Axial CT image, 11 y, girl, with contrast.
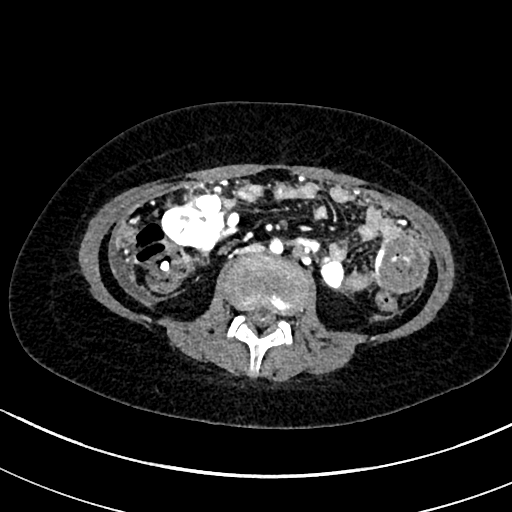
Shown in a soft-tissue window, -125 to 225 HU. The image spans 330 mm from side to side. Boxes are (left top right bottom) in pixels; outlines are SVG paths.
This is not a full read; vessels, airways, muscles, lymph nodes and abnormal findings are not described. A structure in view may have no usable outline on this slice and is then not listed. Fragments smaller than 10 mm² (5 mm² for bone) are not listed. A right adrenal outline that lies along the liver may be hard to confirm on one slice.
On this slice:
Large intestine at outline M152 222L161 227L169 241L182 250L192 263L189 276L185 282L166 293H159L149 288L145 280L146 268L133 259L134 234L137 230Z; (374 290 397 311); 13.2 cm². Small intestine at outline M245 184L262 185L263 196L252 202L237 200L232 210L239 214L240 220L237 226L240 229L220 240L210 252L202 254L190 246H179L170 240L162 228V215L168 208L208 192L230 198Z; (273 182 319 199); outline M371 204L382 211L384 218H392L426 253L429 268L419 287L397 293L373 281L357 291L336 292L324 282L319 257L311 247L285 243L293 238L314 239L319 242V255L323 257L329 254L332 242L344 240L347 242V256L342 262L344 274L347 276L354 272H369L374 269L382 244V233L378 231L373 238L366 240L359 234L358 227L365 222V213Z; (313 205 327 219); (330 187 348 203); 43.0 cm². The bones are at outline M238 316H243L244 319L242 323L245 324L258 338L265 337L273 333L279 327L278 324L281 321H284L290 327L291 342H284L282 344L269 347L264 352L257 371L252 372L248 368L250 361L249 346L234 335H228V331L232 322Z; (271 296 288 309). Skin surface at outline M225 101L291 102L358 112L406 131L439 155L475 200L510 279L511 342L497 364L462 387L375 419L311 429H255L209 425L134 409L66 381L33 360L22 347L12 326L8 292L22 245L52 196L90 155L128 128L171 110Z.